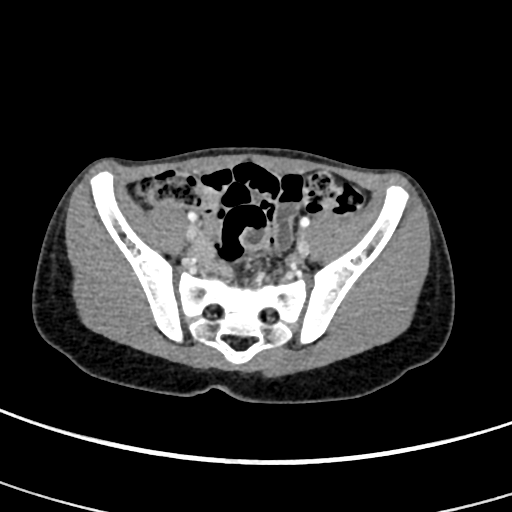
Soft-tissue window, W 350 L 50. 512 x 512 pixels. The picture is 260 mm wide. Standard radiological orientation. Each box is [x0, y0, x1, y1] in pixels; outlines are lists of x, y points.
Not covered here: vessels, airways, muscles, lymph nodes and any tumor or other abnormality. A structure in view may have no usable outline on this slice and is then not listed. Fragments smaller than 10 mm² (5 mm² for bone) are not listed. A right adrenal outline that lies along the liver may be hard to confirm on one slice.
Axial CT, female aged 5, contrast given.
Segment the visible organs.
Small intestine: outline 244,160 251,160 269,170 301,175 302,205 294,217 294,242 284,254 266,250 240,259 233,266 234,276 231,278 214,277 206,273 199,266 198,258 189,252 191,241 202,231 204,223 202,213 206,196 200,174
Large intestine: outline 170,169 185,172 196,178 204,197 202,209 190,210 176,206 153,207 144,203 136,195 134,187 138,180; [276, 260, 283, 272]; outline 317,170 327,170 337,181 347,182 357,186 366,197 364,206 359,211 344,216 336,216 328,212 320,212 312,215 306,213 303,197 304,177 306,173
Skeleton: outline 101,172 111,174 114,198 127,224 171,267 171,282 181,330 181,339 178,341 167,336 157,325 137,275 102,221 91,184 92,178; outline 184,272 195,278 220,281 229,288 251,291 302,280 305,298 295,321 281,319 278,310 272,306 263,307 257,313 257,319 262,323 282,323 291,332 290,337 275,348 258,351 244,362 229,360 217,348 193,335 191,317 183,310 179,290 with a hole 211,302 219,303 225,310 225,318 219,323 212,323 200,315 203,307 with a hole 225,333 253,335 258,341 245,350 236,351 221,339; outline 391,186 399,186 408,195 392,234 346,292 325,330 312,341 302,342 301,331 314,288 315,275 361,241 378,218 384,205 386,191
Outer skin contour: outline 207,148 299,150 356,166 397,170 414,179 439,220 453,271 453,323 438,354 389,385 363,397 271,405 248,403 216,392 181,397 116,385 83,372 52,347 34,323 32,288 46,229 69,185 88,165 103,158 155,160